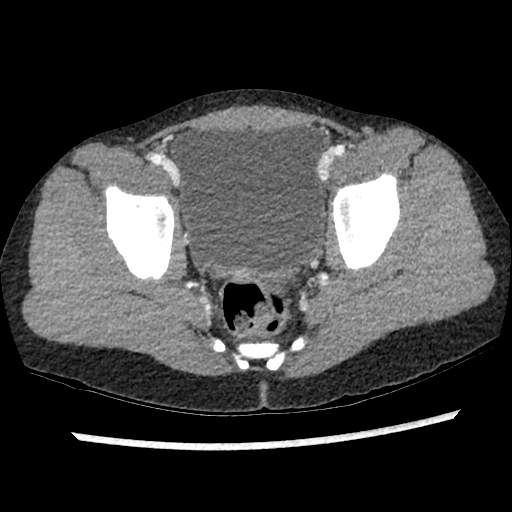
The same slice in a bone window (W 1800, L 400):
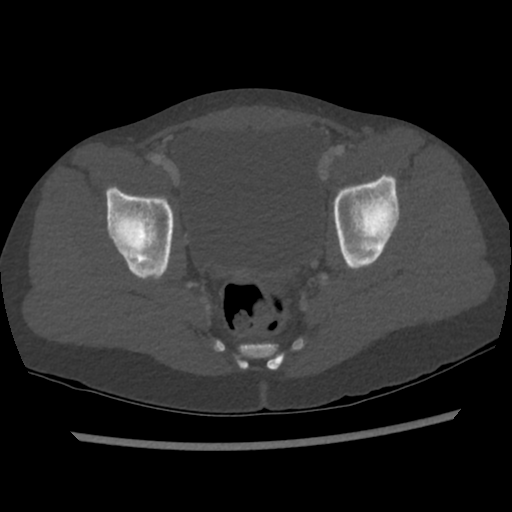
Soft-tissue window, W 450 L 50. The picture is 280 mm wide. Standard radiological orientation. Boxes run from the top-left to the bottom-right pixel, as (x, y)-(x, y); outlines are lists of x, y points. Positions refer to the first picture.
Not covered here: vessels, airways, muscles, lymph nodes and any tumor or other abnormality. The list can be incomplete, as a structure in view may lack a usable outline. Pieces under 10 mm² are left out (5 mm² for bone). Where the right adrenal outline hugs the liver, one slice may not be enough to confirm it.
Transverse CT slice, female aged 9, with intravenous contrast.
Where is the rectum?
Outline (227, 281) (270, 282) (281, 287) (287, 295) (289, 304) (289, 318) (283, 331) (272, 337) (259, 338) (239, 338) (229, 334) (222, 324) (219, 309) (219, 289).
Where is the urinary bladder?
Outline (308, 124) (324, 127) (332, 139) (318, 165) (325, 208) (321, 255) (311, 259) (298, 272) (288, 275) (248, 273) (200, 263) (190, 249) (183, 221) (180, 201) (182, 179) (170, 149) (172, 140) (191, 129) (265, 131).
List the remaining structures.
Bones: outline (109, 186) (116, 186) (132, 195) (163, 196) (171, 207) (174, 227) (170, 258) (166, 270) (159, 278) (142, 279) (134, 275) (109, 237) (106, 228) (105, 196); (213, 340)-(225, 351); (236, 356)-(248, 369); (239, 343)-(277, 357); (266, 353)-(284, 369); (292, 338)-(304, 350); outline (384, 173) (396, 179) (400, 214) (397, 225) (373, 263) (357, 269) (349, 268) (339, 250) (332, 203) (339, 189) (375, 180)
Skin surface: outline (238, 89) (292, 92) (349, 110) (401, 120) (435, 136) (464, 158) (482, 179) (510, 225) (510, 292) (495, 336) (472, 353) (398, 385) (316, 407) (237, 414) (151, 405) (29, 366) (18, 349) (1, 298) (0, 255) (1, 245) (37, 182) (70, 149) (92, 136) (137, 122) (198, 96)